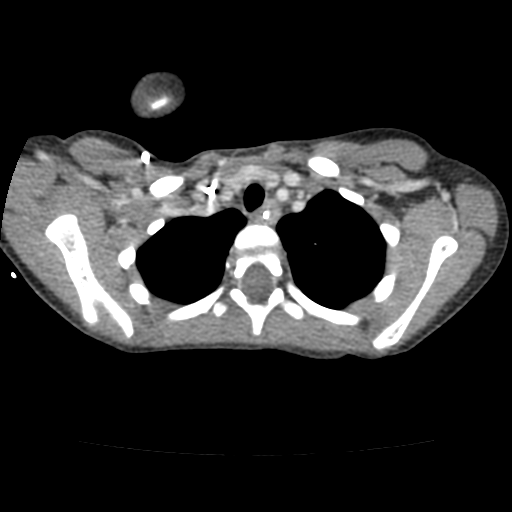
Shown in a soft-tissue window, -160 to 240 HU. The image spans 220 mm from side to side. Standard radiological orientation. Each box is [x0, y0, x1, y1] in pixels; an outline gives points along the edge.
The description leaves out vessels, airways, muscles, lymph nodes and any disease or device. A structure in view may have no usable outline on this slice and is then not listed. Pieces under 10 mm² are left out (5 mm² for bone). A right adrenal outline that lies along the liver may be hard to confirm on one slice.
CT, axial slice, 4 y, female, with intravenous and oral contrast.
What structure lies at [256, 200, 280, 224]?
Esophagus.
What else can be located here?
- Right lung: outline 225,210 237,211 244,218 244,223 235,232 225,254 217,284 201,297 184,303 155,293 138,266 138,251 178,218 209,218; area 11.9 cm²
- Vertebral canal: [242, 264, 274, 298]
- Left lung: outline 324,188 335,190 367,210 377,222 387,248 381,279 367,296 343,309 325,307 296,286 276,230 284,214 301,209 307,200; area 17.6 cm²
- Bone: outline 65,214 75,216 86,245 92,273 104,291 129,317 132,326 131,335 126,335 100,301 95,301 93,304 97,316 96,321 91,323 84,318 80,298 68,273 63,254 45,233 47,227 55,219; [118, 245, 135, 268]; [130, 283, 148, 303]; [147, 218, 164, 234]; [150, 176, 182, 197]; outline 220,288 222,289 221,292 214,302 215,304 218,303 225,307 224,311 220,315 215,314 214,305 212,304 205,312 199,313 192,317 185,319 171,319 169,317 169,315 177,309 193,304 214,293; outline 289,285 316,304 331,310 351,314 357,317 357,321 354,324 336,324 310,313 303,307 301,308 302,316 296,318 288,313 283,304 279,302 266,314 260,332 255,334 253,332 252,319 249,314 230,294 233,289 238,289 245,296 246,301 250,305 265,307 268,304 268,300 273,291 276,288 279,288 282,291 283,301 285,303 289,302 298,306 299,303 289,291; outline 267,252 275,254 279,260 281,273 278,276 275,276 259,260 252,262 245,269 240,277 237,278 234,275 236,262 239,258 244,256 255,257 258,255 265,254; [235, 225, 277, 249]; [308, 156, 338, 176]; [339, 188, 363, 204]; outline 442,236 451,237 457,243 457,248 440,264 433,281 398,340 390,345 377,348 373,344 374,340 402,315 421,289 426,279 432,247 436,240; [374, 274, 394, 301]; [380, 223, 399, 246]
- Body surface (skin): outline 367,128 396,128 413,133 445,154 472,166 493,183 510,210 510,247 487,282 449,320 400,353 377,358 320,359 271,350 123,351 94,339 69,323 41,299 1,254 4,211 1,206 22,153 38,137 89,130 109,131 127,136 160,156 179,159 214,149 315,138; [134, 74, 181, 115]